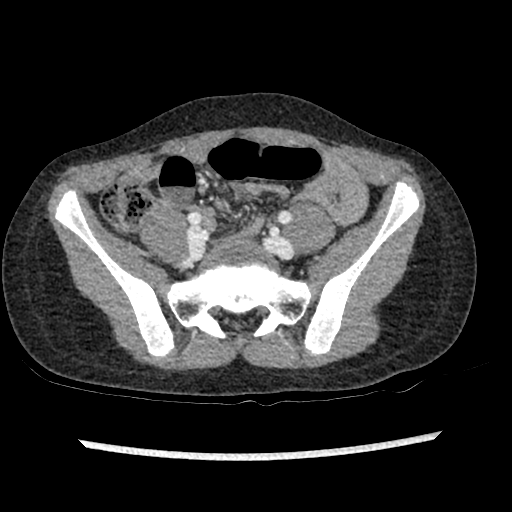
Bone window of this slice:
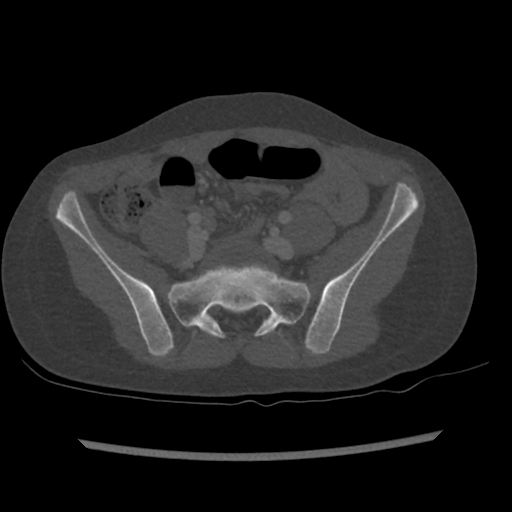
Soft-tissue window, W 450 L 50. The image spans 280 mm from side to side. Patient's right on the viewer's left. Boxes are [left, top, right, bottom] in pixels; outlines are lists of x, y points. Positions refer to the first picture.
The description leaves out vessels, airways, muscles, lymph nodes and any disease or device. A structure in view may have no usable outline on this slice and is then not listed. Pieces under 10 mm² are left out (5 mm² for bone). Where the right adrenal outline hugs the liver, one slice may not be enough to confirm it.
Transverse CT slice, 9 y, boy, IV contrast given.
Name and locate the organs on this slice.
Small intestine: outline 182,153 202,153 204,155 203,162 194,168 197,181 193,201 210,205 216,210 217,226 211,231 204,226 202,217 197,211 183,211 169,203 161,195 154,179 148,181 140,175 126,171 137,164 159,156; outline 233,182 275,183 286,186 289,190 289,193 280,200 273,193 269,192 263,192 258,196 248,196 234,192 230,188 230,184; outline 323,153 340,159 358,172 369,191 368,205 364,215 352,225 344,228 340,227 317,203 293,200 294,195 303,185 323,170; 20.7 cm²
Large intestine: outline 124,174 132,174 142,178 147,183 158,206 147,215 140,228 132,233 121,233 115,230 104,219 98,207 101,191; outline 234,135 278,145 312,146 321,155 322,167 314,176 300,181 260,179 226,181 209,167 205,157 211,147; 20.2 cm²
Bones: outline 70,190 75,192 86,223 103,250 124,271 144,281 154,291 163,317 172,333 173,347 165,355 156,356 149,352 132,305 122,287 98,255 76,233 56,219 56,208 64,194; outline 252,264 265,266 279,277 302,282 308,287 309,301 294,323 279,323 273,331 255,336 270,314 264,305 239,312 220,305 210,307 207,313 217,322 224,337 213,336 196,325 185,326 180,322 167,297 173,284 189,281 218,266 240,268; outline 398,182 403,182 412,189 418,199 418,207 370,257 349,291 340,327 329,350 314,354 304,342 321,292 329,280 350,267 370,246 386,218
Skin surface: outline 256,92 286,94 316,104 367,132 411,148 444,176 466,214 476,260 469,312 450,347 427,365 361,389 234,397 161,395 89,385 55,375 37,364 20,343 1,297 1,241 38,174 67,152 118,136 186,102 210,96